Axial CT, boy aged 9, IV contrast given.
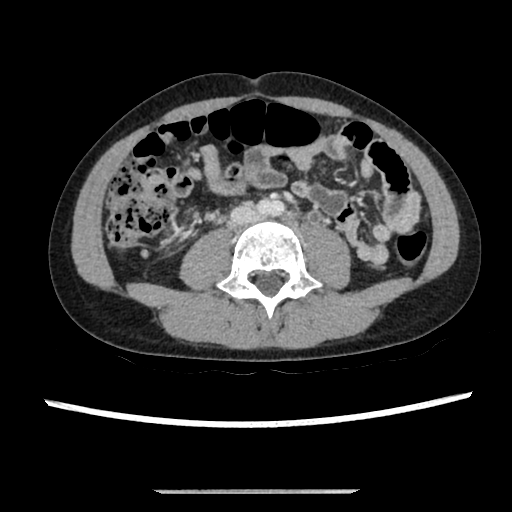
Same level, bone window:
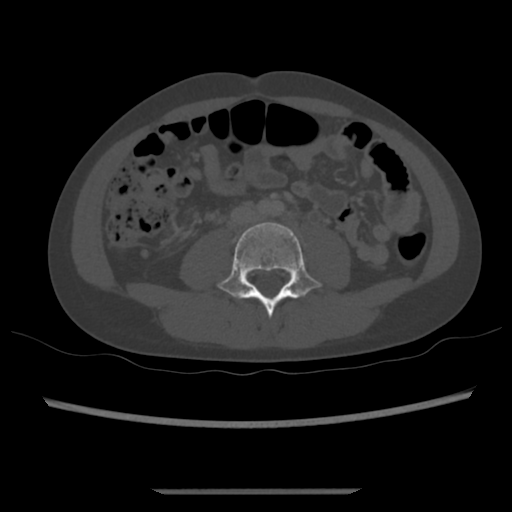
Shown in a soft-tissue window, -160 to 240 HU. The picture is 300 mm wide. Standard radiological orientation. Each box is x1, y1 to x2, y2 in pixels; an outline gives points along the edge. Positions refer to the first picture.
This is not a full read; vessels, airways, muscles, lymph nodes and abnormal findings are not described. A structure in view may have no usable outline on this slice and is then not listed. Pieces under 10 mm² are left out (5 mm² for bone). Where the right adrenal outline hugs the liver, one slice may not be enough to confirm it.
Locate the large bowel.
Outline [128, 156, 134, 158, 136, 169, 145, 180, 163, 180, 169, 184, 177, 200, 177, 214, 151, 238, 140, 237, 132, 247, 119, 248, 111, 244, 105, 236, 105, 198, 114, 172]; x1=224 y1=160 x2=242 y2=181; outline [250, 96, 287, 104, 313, 115, 321, 125, 319, 136, 311, 143, 288, 147, 277, 147, 266, 143, 249, 146, 241, 143, 230, 130, 229, 106]; x1=395 y1=230 x2=428 y2=266.
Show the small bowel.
Outline [225, 106, 229, 133, 249, 148, 258, 145, 280, 149, 307, 146, 323, 134, 336, 134, 340, 126, 349, 120, 365, 122, 374, 132, 374, 137, 387, 141, 409, 168, 413, 190, 421, 197, 416, 225, 407, 232, 391, 231, 383, 241, 389, 257, 382, 264, 374, 263, 358, 257, 356, 249, 331, 216, 291, 191, 290, 184, 295, 180, 302, 180, 310, 186, 318, 182, 332, 190, 346, 191, 359, 216, 358, 235, 371, 246, 377, 244, 379, 241, 372, 234, 372, 229, 374, 224, 382, 221, 380, 173, 374, 169, 372, 176, 364, 179, 359, 172, 362, 151, 351, 145, 345, 147, 347, 157, 343, 161, 317, 153, 306, 171, 285, 155, 275, 155, 269, 162, 274, 169, 286, 174, 287, 183, 268, 189, 255, 189, 247, 184, 245, 193, 241, 195, 219, 196, 209, 188, 199, 147, 209, 142, 214, 145, 222, 177, 232, 183, 243, 177, 244, 152, 228, 153, 225, 143, 207, 131, 183, 142, 168, 144, 156, 160, 159, 168, 175, 164, 181, 170, 193, 165, 200, 170, 202, 177, 187, 197, 178, 198, 166, 179, 150, 180, 141, 174, 137, 159, 131, 152, 141, 138, 162, 123, 198, 116].
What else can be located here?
Bone: outline [262, 222, 275, 222, 293, 232, 301, 248, 305, 271, 320, 283, 318, 287, 311, 288, 297, 298, 281, 299, 270, 317, 257, 298, 238, 298, 218, 286, 232, 270, 234, 251, 240, 236, 249, 227] with a hole [273, 268, 284, 269, 290, 274, 290, 278, 270, 298, 263, 295, 246, 276, 253, 269]
Body surface (skin): outline [284, 71, 320, 76, 368, 97, 412, 127, 450, 165, 475, 213, 481, 243, 479, 272, 464, 305, 440, 327, 407, 343, 367, 353, 307, 361, 208, 361, 144, 355, 113, 347, 85, 331, 62, 306, 52, 283, 48, 261, 54, 212, 69, 177, 81, 159, 132, 108, 178, 82, 219, 72, 257, 76]